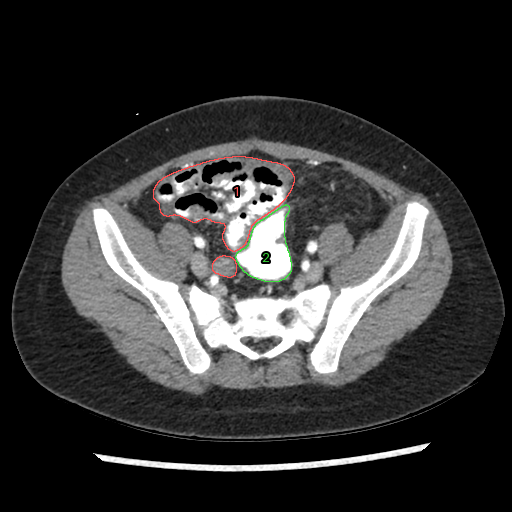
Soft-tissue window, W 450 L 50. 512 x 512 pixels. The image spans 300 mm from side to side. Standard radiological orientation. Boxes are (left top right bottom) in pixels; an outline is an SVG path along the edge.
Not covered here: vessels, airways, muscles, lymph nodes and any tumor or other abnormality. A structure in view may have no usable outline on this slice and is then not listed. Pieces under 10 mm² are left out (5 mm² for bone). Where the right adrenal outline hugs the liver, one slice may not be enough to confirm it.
Axial CT image, 10-year-old boy, contrast-enhanced.
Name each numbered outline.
1: small intestine
2: large intestine
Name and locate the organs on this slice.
Small intestine at outline M232 156L277 162L288 167L294 176L286 198L251 226L245 244L235 251L228 249L222 239L223 223L206 218L192 222L179 215H163L153 198V189L163 177L202 162Z; (212 255 236 277); 29.2 cm². Large intestine: outline M285 204L289 206V211L285 217L284 236L290 256L291 271L284 279L279 281H264L252 277L242 270L236 261L235 255L248 244L255 224Z; 9.7 cm². Bones at outline M97 208H102L110 214L129 250L149 274L177 285L189 312L195 336L209 357V366L203 372L194 373L188 368L172 335L157 316L150 300L117 274L106 261L94 223L93 211Z; outline M320 285L328 287L330 296L322 319L312 330L313 337L309 341L296 339L277 355H261L255 359L225 344L211 346L204 336L207 327L198 323L189 300L192 286L215 296L218 298L220 316L233 326L240 319L235 306L237 302L254 298L291 300L300 292Z with a hole M287 307L298 311V317L288 328L276 320L277 315Z with a hole M245 335H275L280 336L282 341L259 355L240 342L239 339Z; outline M412 202L419 203L428 211L417 258L403 275L370 302L344 342L336 369L327 373L317 371L310 355L325 329L333 301L342 288L365 282L385 263L398 238L407 205Z. Skin surface: outline M247 95L310 100L363 118L412 146L459 190L479 228L503 297L501 325L489 358L479 376L466 389L399 421L363 431L278 441H206L151 433L104 419L54 396L30 373L14 337L12 300L42 213L57 188L94 155L150 122L204 102Z.